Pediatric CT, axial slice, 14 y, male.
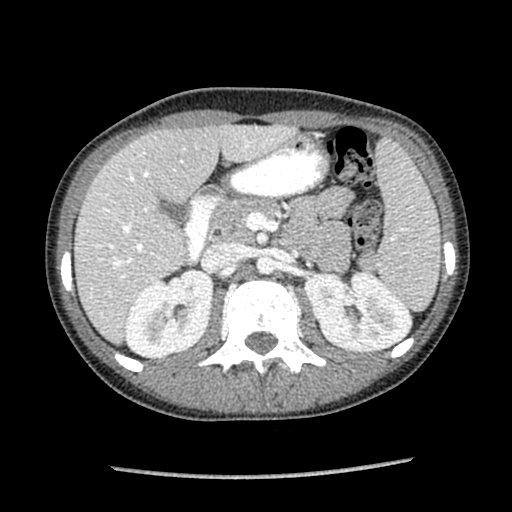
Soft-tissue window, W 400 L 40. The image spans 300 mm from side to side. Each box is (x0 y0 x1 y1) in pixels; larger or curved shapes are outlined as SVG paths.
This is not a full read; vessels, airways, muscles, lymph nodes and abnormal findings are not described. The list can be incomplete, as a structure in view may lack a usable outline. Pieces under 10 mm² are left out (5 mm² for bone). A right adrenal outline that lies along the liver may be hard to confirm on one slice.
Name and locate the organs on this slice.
- Spinal canal: (245 330 277 354)
- Liver: outline M210 125H283L297 130L275 148L254 159L234 161L220 153L208 176L183 201L162 195L156 198L159 210L181 231L183 262L175 270L147 282L136 292L125 314L122 342L120 345L112 343L90 320L76 281L75 233L88 189L104 164L138 136L155 130Z; 68.7 cm²
- Gallbladder: (158 198 189 222); 1.7 cm²
- Spleen: outline M383 138L396 142L409 156L425 181L437 210L439 273L433 296L422 311L404 302L381 278L376 265L385 228V198L378 180L376 159L377 145Z; 27.7 cm²
- Stomach: outline M299 134L315 136L327 152L328 170L318 185L295 195L270 198L237 193L224 184L223 179L226 175L272 154Z; 14.8 cm²
- Pancreas: outline M235 196L273 200L277 204V209L272 217H268L260 211H253L246 215L244 219L246 227L255 232L254 244H247L238 240H221L209 243L210 231L214 219L223 206Z; (358 251 375 272); 7.7 cm²
- Duodenum: outline M211 183L221 185L225 189L227 196L207 228L199 260L197 263L190 265L186 262L182 226L191 216L190 198L192 195L200 187Z; 6.8 cm²
- Small intestine: outline M332 185L344 186L354 192L353 199L342 217L349 230L352 248L351 263L344 273L321 270L312 262L276 244L290 202L301 196L317 194Z; 16.6 cm²
- Large intestine: (327 124 374 190); (346 198 381 252); 12.9 cm²
- Right kidney: outline M193 269L206 273L212 280L209 320L199 340L188 349L161 357H144L134 352L126 343L125 330L130 307L137 295L154 281L166 283Z; 20.1 cm²
- Left kidney: outline M318 274H333L350 288L355 274L372 276L408 309L412 319L409 331L399 341L369 352L348 350L332 343L324 335L305 290L309 281Z; 21.0 cm²
- Bones: (61 253 71 289); (115 354 142 371); outline M259 280L275 282L291 293L298 308L297 326L301 333L298 338L325 361L323 365L304 362L297 372L281 357H268L278 339L265 330L253 331L244 339L245 345L263 358L260 361L262 371L256 368L253 360L232 363L225 370L221 363L199 365L228 338V306L236 290L246 282Z; (391 338 413 357); (444 242 455 273)
- Skin surface: outline M218 86L300 88L369 102L416 122L445 155L457 181L467 219V282L459 306L435 348L409 377L392 389L353 407L317 417L191 421L158 413L116 392L89 367L68 338L50 298L44 259L48 215L62 175L86 144L129 114L178 92Z